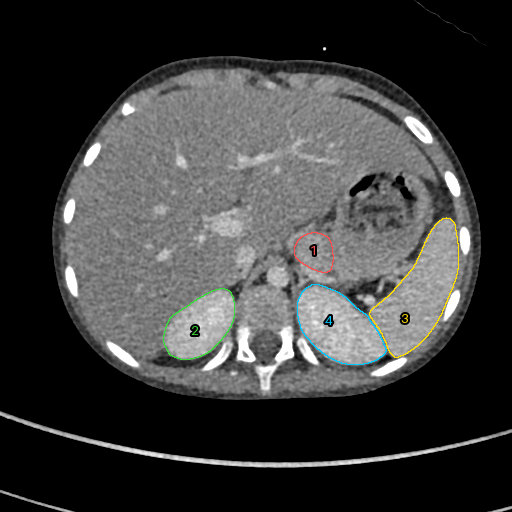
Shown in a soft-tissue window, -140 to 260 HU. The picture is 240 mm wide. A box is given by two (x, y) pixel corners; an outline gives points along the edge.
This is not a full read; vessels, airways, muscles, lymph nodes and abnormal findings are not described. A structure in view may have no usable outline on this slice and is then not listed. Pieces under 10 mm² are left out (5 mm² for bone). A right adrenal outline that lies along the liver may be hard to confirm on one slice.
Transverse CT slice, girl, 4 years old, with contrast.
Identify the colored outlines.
1: pancreas
2: right kidney
3: spleen
4: left kidney
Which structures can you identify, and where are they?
| Organ or tissue | Where |
|---|---|
| Liver | outline (213, 88) (283, 90) (336, 96) (355, 102) (397, 126) (423, 156) (436, 179) (410, 172) (394, 163) (378, 163) (355, 177) (325, 214) (297, 224) (285, 238) (261, 246) (238, 244) (230, 252) (232, 270) (227, 281) (174, 311) (163, 327) (160, 351) (151, 358) (139, 358) (105, 333) (79, 288) (72, 260) (73, 227) (78, 204) (109, 141) (134, 111) (165, 94) |
| Right kidney | outline (219, 288) (229, 290) (234, 301) (234, 317) (226, 334) (210, 351) (201, 356) (180, 359) (170, 355) (163, 342) (169, 318) (197, 298) |
| Spinal canal | (251, 329)-(281, 361) |
| Pancreas | (294, 232)-(333, 272) |
| Left adrenal gland | (294, 269)-(308, 287) |
| Left kidney | outline (311, 284) (319, 284) (339, 292) (365, 313) (378, 331) (386, 349) (385, 353) (368, 363) (346, 364) (317, 349) (302, 332) (297, 316) (298, 298) |
| Stomach | outline (379, 165) (397, 166) (421, 180) (430, 195) (430, 215) (422, 234) (402, 262) (373, 279) (351, 281) (338, 276) (334, 268) (332, 233) (337, 201) (357, 178) |
| Spleen | outline (446, 217) (455, 224) (458, 243) (458, 269) (453, 287) (428, 335) (407, 353) (394, 357) (369, 312) (413, 267) (431, 229) |
| Bones | (64, 199)-(74, 222); (65, 266)-(77, 295); (84, 143)-(100, 165); (107, 342)-(137, 366); (122, 103)-(134, 114); (204, 339)-(231, 370); (237, 327)-(255, 361); (256, 364)-(276, 390); (275, 326)-(293, 362); (298, 338)-(317, 363); (372, 357)-(406, 375); (405, 117)-(432, 142); (444, 290)-(459, 319); (445, 171)-(459, 196); (459, 227)-(470, 253) |
| Skin surface | outline (203, 56) (325, 60) (364, 68) (408, 93) (445, 136) (463, 168) (475, 201) (480, 230) (479, 267) (473, 293) (460, 324) (443, 348) (420, 368) (378, 389) (346, 397) (208, 399) (163, 391) (130, 377) (104, 360) (80, 334) (60, 294) (52, 252) (54, 207) (64, 177) (90, 131) (126, 88) (160, 66) |